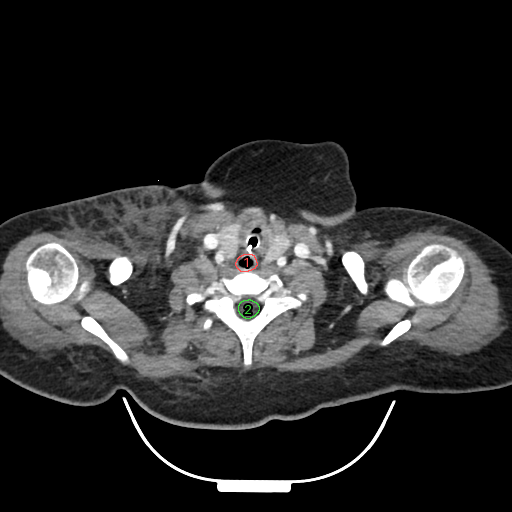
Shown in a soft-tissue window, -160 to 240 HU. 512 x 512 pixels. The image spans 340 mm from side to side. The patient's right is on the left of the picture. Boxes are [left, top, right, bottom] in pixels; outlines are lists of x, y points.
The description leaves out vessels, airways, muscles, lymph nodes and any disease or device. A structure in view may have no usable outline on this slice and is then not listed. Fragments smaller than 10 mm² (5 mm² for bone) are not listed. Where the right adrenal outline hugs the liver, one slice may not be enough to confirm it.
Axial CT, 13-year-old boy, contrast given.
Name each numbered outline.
1: esophagus
2: spinal canal
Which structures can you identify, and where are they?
- Esophagus: [235, 254, 257, 271]
- Spinal canal: [238, 299, 259, 318]
- Bones: [27, 243, 77, 303]; outline 85,317 92,318 102,328 108,337 125,353 125,359 119,358 106,342 82,326 81,321; [110, 257, 132, 285]; [187, 293, 202, 303]; [204, 320, 211, 328]; outline 225,296 231,298 235,315 245,322 255,318 263,309 265,300 269,298 285,296 294,298 300,303 275,316 258,332 253,339 251,346 251,362 246,364 244,362 244,350 239,336 214,311 206,307 207,301; outline 245,272 255,274 266,281 271,276 275,275 280,280 281,285 279,287 273,287 277,285 277,282 274,279 272,279 267,285 267,287 257,294 242,293 237,295 232,293 227,288 223,280 231,280 238,274; outline 347,252 355,252 362,259 363,278 366,284 366,291 364,293 359,289 342,262 342,258 344,254; outline 404,320 409,321 409,328 388,343 382,343 392,329 399,322; outline 436,244 447,246 462,261 463,273 455,289 445,299 433,303 425,302 411,291 408,294 413,302 412,305 393,299 386,291 388,283 397,280 408,289 410,287 407,280 408,269 411,263 426,247
- Skin surface: outline 264,139 331,142 341,148 347,158 355,194 362,205 410,208 447,216 482,231 510,249 510,386 464,393 399,391 327,407 297,419 274,420 243,429 203,429 159,419 124,395 115,395 94,405 71,405 44,397 1,377 2,221 31,210 122,188 189,184 198,180 227,151